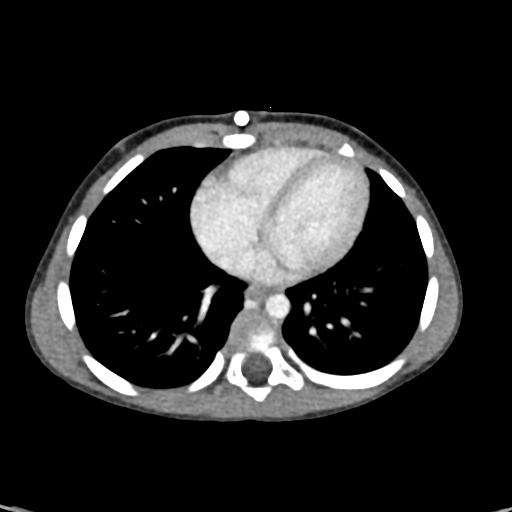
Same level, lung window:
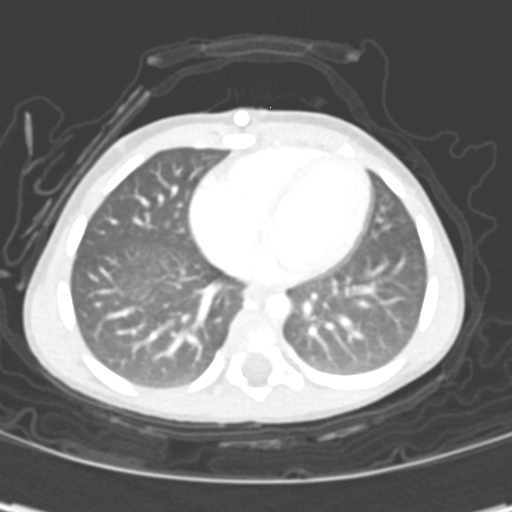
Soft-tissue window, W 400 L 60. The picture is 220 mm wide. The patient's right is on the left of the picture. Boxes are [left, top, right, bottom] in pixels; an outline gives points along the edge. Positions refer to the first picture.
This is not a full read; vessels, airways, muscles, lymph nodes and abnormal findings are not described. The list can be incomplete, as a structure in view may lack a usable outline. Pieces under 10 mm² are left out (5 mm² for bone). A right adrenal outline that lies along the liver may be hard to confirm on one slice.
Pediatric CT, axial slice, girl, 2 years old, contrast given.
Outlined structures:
[{"structure": "right lung", "location": ["outline 180,147 214,148 228,152 195,188 189,203 188,222 191,235 205,258 244,287 241,307 208,366 194,379 184,383 155,387 123,377 92,353 78,327 70,276 88,221 102,201 152,155 with a hole 211,283 218,283 221,287 214,295 204,321 194,331 199,344 184,342 171,356 166,356 164,352 174,335 194,323 201,291"]},
{"structure": "right nipple area", "location": ["[114, 139, 125, 150]"]},
{"structure": "heart", "location": ["outline 280,144 316,148 353,160 366,174 368,201 359,233 342,257 303,281 287,286 269,286 240,278 210,260 192,228 190,208 196,192 212,169 249,150"]},
{"structure": "vertebral canal", "location": ["outline 254,353 260,353 265,355 268,358 271,365 271,370 267,379 265,382 259,384 253,384 242,373 243,360 250,354"]},
{"structure": "esophagus", "location": ["[250, 285, 268, 303]"]},
{"structure": "left lung", "location": ["outline 370,173 384,182 411,217 425,259 426,278 419,316 406,343 384,363 362,370 354,366 338,367 329,354 324,363 313,356 308,359 301,357 283,330 295,309 288,290 330,274 349,258 358,245 372,209 with a hole 371,281 376,283 374,296 346,297 343,294 347,285 with a hole 312,291 318,294 314,304 315,315 322,320 334,321 342,313 360,328 364,338 350,343 339,325 340,343 321,325 318,332 328,344 327,353 315,340 308,338 305,334 307,324 301,317 299,305"]},
{"structure": "bone", "location": ["outline 62,282 68,288 73,310 74,321 70,329 64,323 58,307 57,291 60,283", "[67, 216, 85, 255]", "outline 84,356 92,358 126,381 131,386 135,394 130,395 121,393 104,383 89,368 84,359", "outline 137,155 140,155 142,157 142,160 110,190 104,192 105,186 115,173 130,159", "[190, 352, 223, 391]", "[225, 135, 253, 147]", "outline 238,353 244,354 241,361 240,370 241,374 246,380 246,386 249,388 268,387 270,389 261,401 256,400 243,390 240,386 231,383 227,377 228,369 232,358", "outline 263,332 267,334 269,332 272,333 272,340 268,346 277,348 284,361 301,376 303,384 299,389 294,389 285,383 277,383 275,385 272,385 268,382 268,378 273,369 271,360 262,351 258,349 257,350 251,346 252,336 259,335", "outline 289,350 291,350 295,356 309,368 317,372 336,376 364,374 383,368 398,360 403,360 403,362 393,374 377,385 357,389 333,388 315,382 309,378 301,366 289,354", "[339, 144, 353, 156]", "[380, 169, 405, 196]", "[417, 216, 433, 256]", "outline 433,277 436,279 438,285 436,305 432,318 427,326 424,329 422,329 422,308 428,284"]},
{"structure": "body surface (skin)", "location": ["outline 236,110 312,113 340,120 378,143 416,182 449,244 462,294 457,331 444,353 426,370 367,403 322,417 293,421 198,421 153,415 96,398 59,378 39,359 31,346 25,324 28,289 66,206 91,169 115,144 149,125 175,117"]}]